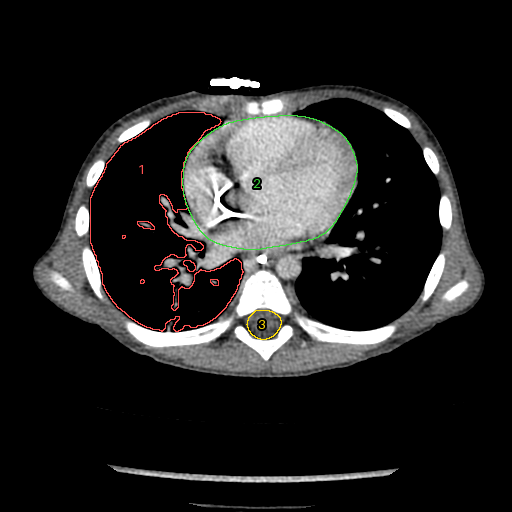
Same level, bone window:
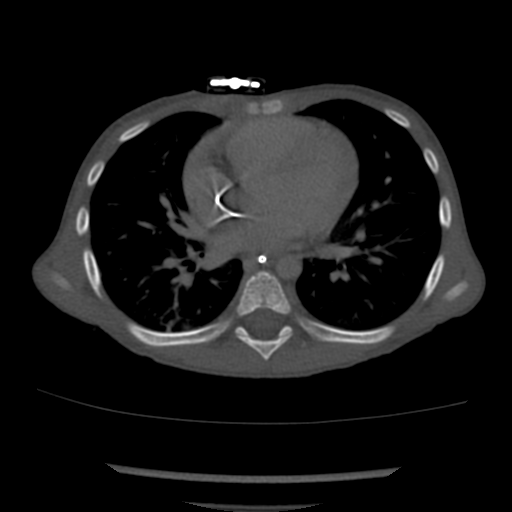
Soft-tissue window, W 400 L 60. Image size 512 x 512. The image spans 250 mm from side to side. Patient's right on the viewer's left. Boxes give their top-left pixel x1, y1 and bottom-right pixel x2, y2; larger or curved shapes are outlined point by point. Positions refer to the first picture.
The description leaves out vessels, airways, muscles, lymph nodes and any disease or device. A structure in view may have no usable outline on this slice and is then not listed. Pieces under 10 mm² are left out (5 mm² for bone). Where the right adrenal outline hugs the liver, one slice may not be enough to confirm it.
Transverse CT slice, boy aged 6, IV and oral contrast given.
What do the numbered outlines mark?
1: right lung
2: heart
3: vertebral canal
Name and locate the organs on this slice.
| Label | Position |
|---|---|
| Right lung | outline [178, 112, 204, 112, 221, 121, 203, 133, 183, 163, 181, 187, 187, 208, 175, 212, 167, 197, 159, 196, 171, 229, 187, 240, 200, 242, 203, 248, 195, 250, 188, 244, 184, 257, 171, 254, 154, 268, 174, 268, 178, 272, 170, 280, 174, 285, 171, 306, 174, 310, 178, 306, 178, 289, 181, 286, 188, 288, 200, 269, 213, 270, 236, 258, 241, 262, 243, 272, 235, 293, 215, 318, 203, 325, 185, 325, 175, 331, 173, 326, 179, 318, 176, 316, 161, 331, 129, 317, 106, 292, 90, 243, 90, 197, 106, 163, 120, 145]; x1=183 y1=260 x2=195 y2=271; area 44.9 cm² |
| Heart | outline [278, 115, 319, 120, 346, 138, 355, 156, 357, 172, 343, 209, 325, 233, 306, 241, 243, 249, 208, 239, 195, 224, 184, 199, 182, 178, 188, 153, 203, 137, 223, 124]; area 45.5 cm² |
| Vertebral canal | x1=246 y1=310 x2=281 y2=339 |
| Esophagus | x1=255 y1=251 x2=269 y2=266 |
| Left lung | outline [336, 99, 365, 104, 404, 128, 421, 150, 439, 190, 437, 218, 441, 241, 421, 290, 400, 315, 369, 329, 345, 329, 321, 321, 306, 309, 296, 292, 296, 281, 302, 272, 304, 259, 340, 262, 341, 268, 331, 271, 329, 279, 332, 282, 338, 279, 347, 281, 350, 275, 344, 260, 362, 253, 357, 245, 343, 245, 330, 239, 358, 187, 356, 150, 339, 128, 325, 119, 301, 113, 313, 104] with a hole [360, 227, 366, 231, 366, 237, 362, 242, 352, 243, 353, 235] with a hole [365, 249, 382, 262, 372, 264, 363, 252]; area 46.9 cm² |
| Bone | x1=53 y1=274 x2=71 y2=289; x1=75 y1=207 x2=88 y2=235; outline [86, 249, 88, 249, 92, 253, 98, 269, 100, 280, 99, 292, 101, 297, 99, 297, 92, 288, 85, 272, 82, 255, 84, 250]; x1=86 y1=161 x2=103 y2=185; x1=119 y1=121 x2=148 y2=141; outline [230, 319, 228, 326, 222, 332, 206, 342, 175, 346, 150, 346, 140, 341, 130, 332, 129, 329, 129, 325, 133, 323, 147, 330, 162, 333, 173, 333, 196, 330]; outline [238, 326, 242, 327, 249, 336, 255, 340, 274, 340, 278, 337, 280, 330, 284, 326, 289, 326, 292, 329, 292, 331, 291, 335, 285, 342, 275, 350, 267, 359, 264, 359, 257, 351, 237, 336, 235, 329]; x1=236 y1=271 x2=290 y2=315; x1=247 y1=99 x2=282 y2=114; outline [298, 318, 346, 331, 361, 332, 390, 326, 392, 328, 392, 331, 383, 340, 371, 344, 330, 342, 323, 341, 313, 336, 300, 324]; x1=385 y1=109 x2=409 y2=127; outline [440, 255, 442, 255, 444, 258, 443, 270, 433, 291, 426, 299, 424, 299, 423, 298, 427, 278, 434, 263]; x1=424 y1=148 x2=438 y2=172; x1=439 y1=197 x2=452 y2=228; x1=445 y1=281 x2=467 y2=299 |
| Body surface (skin) | outline [314, 86, 357, 88, 386, 96, 412, 110, 431, 131, 449, 167, 467, 236, 483, 276, 481, 292, 466, 311, 390, 351, 345, 367, 298, 377, 234, 377, 183, 369, 141, 355, 98, 327, 67, 313, 40, 290, 34, 275, 36, 264, 58, 230, 86, 157, 117, 120, 152, 102, 192, 92, 277, 93] |